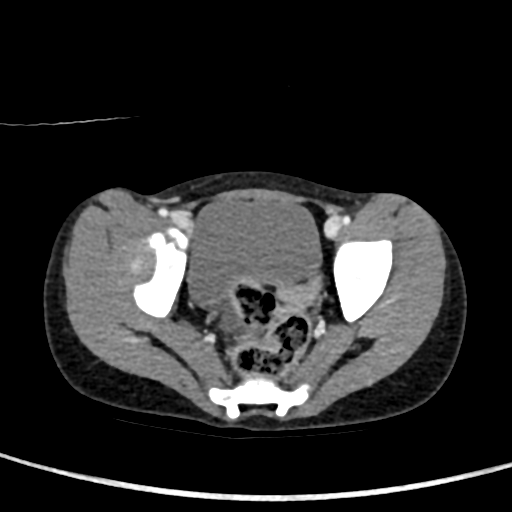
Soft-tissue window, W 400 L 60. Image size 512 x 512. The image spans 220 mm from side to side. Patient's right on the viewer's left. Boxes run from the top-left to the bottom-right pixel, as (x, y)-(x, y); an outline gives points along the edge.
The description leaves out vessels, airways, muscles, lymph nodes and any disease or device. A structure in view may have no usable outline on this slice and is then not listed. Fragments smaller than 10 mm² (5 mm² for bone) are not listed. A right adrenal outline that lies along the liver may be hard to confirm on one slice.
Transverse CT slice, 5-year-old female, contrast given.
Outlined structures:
Large intestine: outline (321, 269) (325, 282) (323, 291) (309, 313) (312, 338) (301, 358) (290, 365) (266, 341) (264, 329) (251, 329) (239, 320) (227, 292) (242, 278) (303, 282); 10.1 cm²
Urinary bladder: outline (219, 200) (275, 201) (305, 207) (311, 213) (317, 231) (321, 249) (319, 267) (298, 280) (253, 275) (239, 277) (211, 301) (204, 304) (194, 302) (188, 294) (187, 275) (196, 224) (201, 209); 19.1 cm²
Rectum: outline (246, 340) (259, 340) (267, 344) (292, 369) (291, 371) (280, 379) (243, 377) (238, 375) (233, 370) (230, 363) (230, 353) (237, 344); 3.3 cm²
Right proximal femur: (129, 257)-(146, 275)
Other bones: outline (155, 233) (162, 234) (167, 244) (172, 242) (175, 248) (182, 251) (186, 256) (184, 272) (174, 300) (169, 311) (163, 317) (153, 316) (145, 312) (137, 305) (134, 298) (135, 287) (147, 283) (154, 275) (156, 253) (150, 246) (148, 239); (168, 228)-(187, 249); outline (250, 379) (270, 381) (284, 392) (293, 392) (305, 384) (308, 386) (306, 390) (307, 397) (302, 403) (290, 406) (282, 416) (276, 413) (278, 404) (275, 402) (238, 403) (237, 408) (239, 414) (234, 418) (231, 418) (227, 414) (224, 405) (215, 403) (210, 398) (209, 391) (212, 388) (233, 390); outline (380, 240) (388, 240) (391, 243) (392, 254) (391, 266) (383, 291) (359, 317) (348, 321) (342, 311) (334, 277) (334, 262) (338, 250) (348, 242)
Skin surface: outline (246, 170) (278, 172) (346, 190) (397, 194) (421, 206) (438, 222) (461, 265) (466, 290) (466, 320) (454, 365) (430, 398) (409, 411) (378, 421) (332, 428) (261, 432) (220, 429) (125, 411) (87, 397) (67, 381) (48, 344) (43, 286) (54, 239) (70, 211) (86, 198) (107, 189) (156, 191) (201, 176)